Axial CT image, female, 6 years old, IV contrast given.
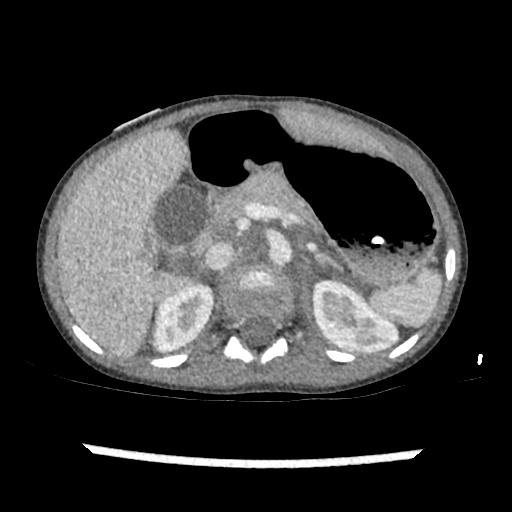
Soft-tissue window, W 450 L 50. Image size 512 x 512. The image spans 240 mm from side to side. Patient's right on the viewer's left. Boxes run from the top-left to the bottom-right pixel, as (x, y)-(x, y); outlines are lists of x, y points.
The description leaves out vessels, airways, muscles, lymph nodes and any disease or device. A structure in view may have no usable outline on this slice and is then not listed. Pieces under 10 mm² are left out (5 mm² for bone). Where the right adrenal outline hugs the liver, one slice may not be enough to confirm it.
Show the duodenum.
Outline (209, 192) (227, 194) (223, 200) (220, 209) (220, 213) (227, 225) (223, 235) (211, 243) (202, 255) (199, 255) (194, 246) (207, 231) (211, 220) (212, 210) (208, 201).
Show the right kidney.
Outline (195, 284) (206, 284) (210, 286) (213, 293) (213, 308) (206, 323) (196, 336) (183, 346) (163, 353) (155, 351) (153, 349) (153, 326) (158, 305) (172, 294).
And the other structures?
Spinal canal: (239, 312)-(275, 345)
Liver: outline (165, 128) (178, 131) (184, 166) (178, 178) (159, 189) (152, 198) (146, 213) (146, 229) (155, 246) (156, 268) (198, 281) (156, 301) (140, 348) (133, 355) (121, 358) (105, 349) (83, 329) (64, 300) (58, 269) (58, 231) (70, 198) (104, 156) (133, 138); outline (279, 108) (322, 114) (357, 126) (381, 142) (393, 155) (298, 135) (278, 113) (277, 110)
Gallbladder: outline (175, 184) (185, 184) (194, 188) (204, 197) (210, 209) (207, 227) (192, 246) (202, 265) (202, 272) (196, 276) (177, 275) (170, 269) (159, 243) (152, 236) (149, 228) (149, 212) (154, 200) (163, 189)
Spleen: outline (427, 268) (435, 268) (441, 273) (442, 288) (431, 316) (420, 327) (409, 327) (393, 321) (376, 311) (369, 304) (368, 296) (373, 289) (379, 286) (412, 281)
Stomach: outline (246, 107) (270, 110) (298, 138) (378, 153) (408, 169) (429, 197) (441, 229) (439, 243) (428, 263) (417, 274) (398, 282) (375, 284) (365, 281) (348, 266) (301, 198) (275, 170) (261, 169) (241, 185) (222, 192) (208, 189) (196, 181) (185, 155) (185, 137) (191, 123) (206, 114)
Pancreas: outline (264, 170) (275, 172) (283, 180) (306, 208) (311, 216) (312, 222) (309, 222) (299, 213) (284, 207) (265, 205) (259, 201) (247, 202) (243, 210) (244, 215) (238, 219) (228, 220) (224, 217) (222, 207) (228, 195)
Left adrenal gland: (314, 249)-(345, 272)
Left kidney: outline (320, 280) (333, 280) (352, 288) (376, 313) (396, 326) (397, 341) (373, 352) (351, 351) (331, 343) (319, 329) (313, 313) (313, 288)
Skeleton: (74, 327)-(100, 352); (153, 354)-(185, 367); (225, 338)-(251, 361); (251, 272)-(269, 283); (262, 339)-(287, 361); (328, 350)-(352, 361); (391, 336)-(416, 357); (446, 251)-(455, 277)
Outer skin contour: outline (237, 95) (315, 98) (350, 108) (403, 134) (428, 157) (442, 176) (456, 204) (465, 234) (465, 281) (455, 313) (442, 336) (424, 356) (406, 369) (375, 383) (336, 393) (220, 395) (176, 391) (121, 381) (98, 371) (72, 349) (57, 329) (40, 291) (36, 253) (45, 208) (66, 171) (106, 135) (140, 116) (187, 100)